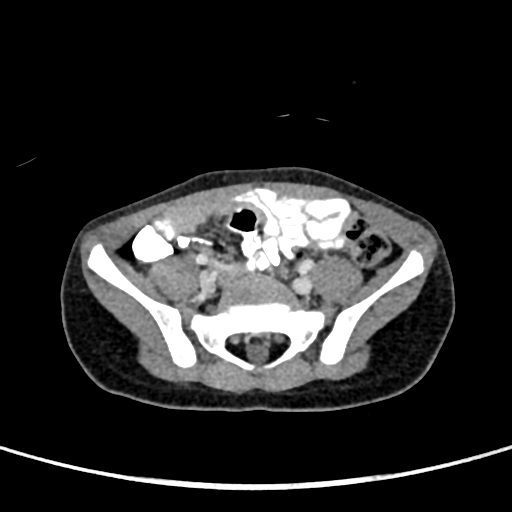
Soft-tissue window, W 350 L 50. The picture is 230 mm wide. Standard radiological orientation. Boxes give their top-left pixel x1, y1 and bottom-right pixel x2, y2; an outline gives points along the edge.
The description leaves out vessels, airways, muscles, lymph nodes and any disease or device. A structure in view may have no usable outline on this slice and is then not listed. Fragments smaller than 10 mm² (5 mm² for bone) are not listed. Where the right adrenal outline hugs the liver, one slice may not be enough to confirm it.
CT, axial slice, boy, 2 years old, contrast given.
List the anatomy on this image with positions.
Small bowel: outline [254, 188, 265, 188, 288, 197, 346, 199, 358, 213, 349, 216, 343, 224, 343, 248, 311, 250, 298, 247, 292, 258, 283, 257, 279, 266, 248, 273, 219, 286, 216, 272, 209, 267, 203, 252, 176, 247, 150, 223, 157, 214, 172, 206]. The large bowel is at x1=132 y1=225 x2=173 y2=262; x1=294 y1=249 x2=306 y2=261; x1=342 y1=215 x2=391 y2=268. The bone is at outline [98, 244, 101, 245, 112, 263, 132, 285, 150, 299, 178, 311, 181, 329, 194, 350, 195, 361, 192, 365, 182, 367, 175, 363, 160, 327, 150, 311, 132, 295, 109, 282, 88, 265, 91, 251]; outline [273, 303, 283, 304, 290, 311, 320, 312, 323, 315, 323, 324, 314, 339, 303, 350, 270, 367, 267, 366, 280, 358, 290, 347, 291, 339, 287, 334, 274, 331, 247, 331, 227, 336, 223, 345, 225, 350, 253, 367, 245, 369, 209, 351, 191, 326, 195, 315, 211, 317, 227, 312, 233, 306]; outline [412, 251, 417, 252, 421, 256, 422, 271, 394, 286, 375, 299, 355, 323, 345, 344, 341, 358, 332, 364, 323, 362, 320, 359, 322, 347, 331, 333, 339, 314, 366, 299, 387, 283, 399, 270]. The body surface (skin) is at outline [278, 166, 312, 168, 348, 180, 414, 212, 436, 231, 451, 269, 454, 312, 445, 340, 427, 372, 409, 389, 389, 399, 362, 407, 319, 413, 173, 410, 113, 394, 94, 383, 68, 344, 60, 305, 64, 269, 81, 230, 102, 214, 203, 173].